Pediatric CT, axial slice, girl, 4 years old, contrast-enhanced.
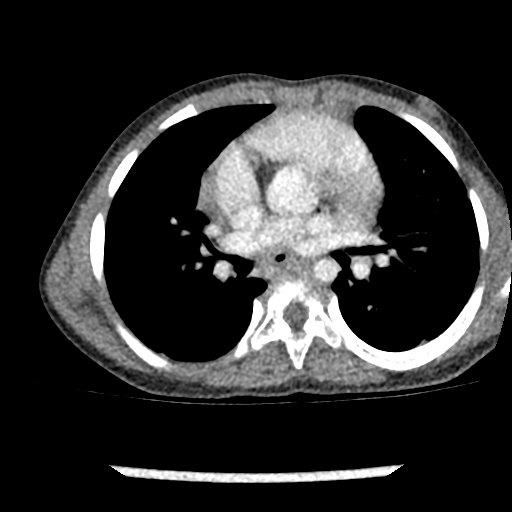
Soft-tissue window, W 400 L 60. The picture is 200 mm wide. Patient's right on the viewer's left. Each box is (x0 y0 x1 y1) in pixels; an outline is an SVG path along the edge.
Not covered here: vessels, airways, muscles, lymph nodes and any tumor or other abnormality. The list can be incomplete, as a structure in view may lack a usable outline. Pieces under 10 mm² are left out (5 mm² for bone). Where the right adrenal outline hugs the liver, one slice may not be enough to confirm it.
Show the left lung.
Outline M364 106L384 110L412 126L449 163L463 185L477 231V274L459 312L434 337H423L412 347L398 351L375 347L359 337L346 322L338 294L333 289L340 274L349 288L362 281L369 285L372 270L389 268L393 261L421 277V273L402 259L395 243L430 233L411 229L385 237L380 213L386 203L388 187L374 152L354 121L356 113Z with a hole M410 245H428L430 255L406 251Z.
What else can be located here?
- Spinal canal: (284 301 307 323)
- Right lung: outline M264 105L270 106L271 110L231 138L201 170L193 211L205 222L196 231L199 236L198 255L191 269L196 272L210 266L211 275L232 290L241 282L254 278L264 282L265 288L252 298L251 315L245 330L224 353L210 359H176L147 345L129 327L112 300L104 270L106 225L112 203L134 163L169 128L219 108Z with a hole M172 214L181 227L191 229L196 235L181 238L177 234L178 228L169 222Z; (236 260 250 276)
- Heart: outline M292 112L322 114L345 123L366 147L379 175V203L368 228L357 237L322 251L270 244L245 235L224 218L215 199L214 175L228 150L254 127Z
- Thymus: outline M226 148L218 160L213 171L212 196L214 208L212 210H207L200 206V194L204 176L212 163Z
- Esophagus: (271 249 292 264)
- Left nipple region: (416 96 441 118)
- Bones: (90 216 103 276); (109 152 136 193); outline M121 330H124L145 348L162 359L164 364L161 366H156L143 359L127 343L121 333Z; (163 105 195 126); outline M296 281L303 284L308 296L325 308L334 300L350 330L366 344L385 352H404L432 341L454 322L478 289L481 290V299L473 319L450 347L426 363L409 369L375 365L343 343L333 346L319 336L310 341L299 366L294 364L286 344L278 339L258 348L250 346L243 354L237 355L238 345L251 324L254 304L258 302L265 307L281 284Z with a hole M294 298L302 300L308 307L305 333L299 339L292 335L282 316L283 309Z; outline M407 115L414 116L422 120L435 130L450 148L455 158V163H452L421 131L413 125L406 118Z; (470 192 487 246); (502 285 508 293)
- Skin surface: outline M232 74L283 78L350 74L374 78L428 98L464 129L504 194L511 233V278L504 319L493 344L473 366L440 384L394 392L236 399L177 398L148 393L125 383L90 359L62 333L44 305L40 275L48 249L88 177L118 136L150 107L183 88Z